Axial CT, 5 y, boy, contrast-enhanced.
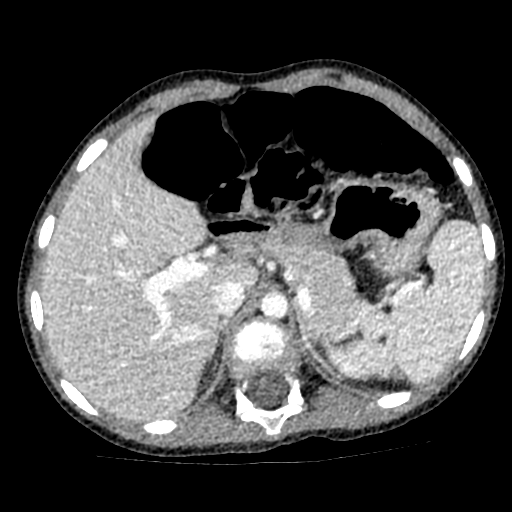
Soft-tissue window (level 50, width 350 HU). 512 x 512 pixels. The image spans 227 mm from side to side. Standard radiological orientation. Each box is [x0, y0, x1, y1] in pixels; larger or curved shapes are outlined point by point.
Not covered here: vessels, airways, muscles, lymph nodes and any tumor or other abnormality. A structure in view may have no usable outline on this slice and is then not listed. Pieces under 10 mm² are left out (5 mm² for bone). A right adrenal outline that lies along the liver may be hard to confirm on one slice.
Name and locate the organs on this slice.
- Spinal canal: [247, 368, 288, 406]
- Liver: outline 152,113 155,115 137,149 137,171 149,185 190,204 203,220 205,236 201,242 157,269 145,281 143,291 150,297 160,298 188,282 199,282 207,264 216,260 245,264 255,268 258,275 253,283 225,279 210,289 218,317 199,384 189,404 157,421 134,422 101,408 62,374 46,334 40,275 56,225 79,181 119,135
- Spleen: outline 453,219 466,220 476,227 484,262 479,307 459,352 440,376 423,385 413,385 401,379 381,381 369,376 342,346 351,341 380,342 388,335 393,307 411,290 423,288 431,281 434,270 426,257 426,248 437,229
- Stomach: outline 351,180 410,184 424,188 438,198 443,209 442,217 413,269 403,274 382,272 370,263 361,243 342,249 327,249 283,240 272,233 277,224 321,223 339,188
- Pancreas: outline 269,239 305,244 342,258 357,295 387,317 385,335 376,341 369,340 358,327 337,341 322,342 315,338 307,326 307,315 313,303 310,289 296,279 287,262 265,251 263,246
- Duodenum: [206, 217, 274, 242]
- Large intestine: outline 320,83 362,92 387,104 439,148 451,164 455,180 449,185 441,185 417,175 367,173 328,183 321,203 310,211 232,216 211,213 143,178 138,166 140,147 156,119 168,109 195,100 226,100 249,89 287,91
- Right adrenal gland: outline 223,320 227,321 224,332 222,334 221,330 219,330 212,357 208,361 217,328 220,322
- Left adrenal gland: outline 295,308 298,308 300,311 303,328 313,347 318,354 336,372 336,375 332,374 328,369 319,363 308,350 300,332 299,324 295,313
- Left kidney: outline 329,344 333,344 340,348 362,370 364,374 362,379 348,377 333,367 324,353 324,347
- Bones: [30, 293, 43, 327]; [39, 217, 53, 246]; [62, 381, 94, 413]; [78, 140, 106, 170]; [145, 420, 174, 433]; [236, 322, 282, 360]; outline 295,382 299,387 299,392 302,399 301,408 297,413 292,414 286,418 277,432 269,433 261,424 255,421 246,421 238,413 236,396 238,392 240,392 255,408 265,411 274,411 283,407 288,402 288,397 292,385; [379, 392, 408, 407]; [454, 159, 471, 184]; [462, 314, 483, 355]; [482, 226, 494, 258]
- Skin surface: outline 320,59 350,62 397,84 439,120 479,170 495,207 507,254 499,308 481,354 460,384 439,404 399,427 375,435 352,440 309,439 261,453 203,457 145,455 110,443 82,425 58,403 38,373 22,333 17,301 20,263 30,227 46,192 88,132 121,102 160,78 187,70 257,73